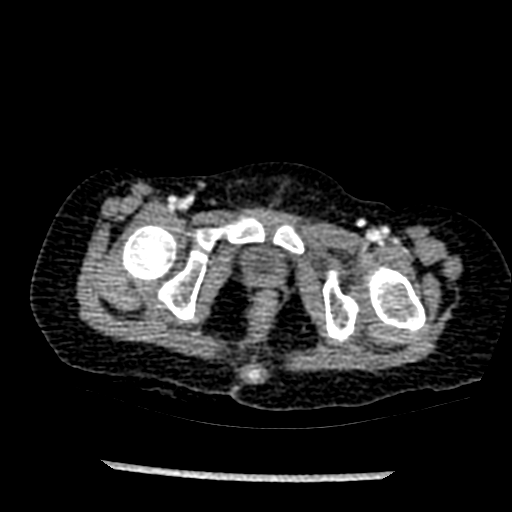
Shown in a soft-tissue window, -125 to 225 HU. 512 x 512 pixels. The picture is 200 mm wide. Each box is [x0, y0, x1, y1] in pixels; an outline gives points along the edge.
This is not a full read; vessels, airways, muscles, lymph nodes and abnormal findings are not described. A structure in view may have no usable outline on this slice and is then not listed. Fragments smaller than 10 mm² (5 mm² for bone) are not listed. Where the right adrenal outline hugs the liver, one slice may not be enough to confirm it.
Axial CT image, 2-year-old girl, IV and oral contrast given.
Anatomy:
| Structure | Location |
|---|---|
| Right proximal femur | [124, 226, 176, 278]; 3.4 cm² |
| Urinary bladder | [238, 245, 289, 282]; 2.5 cm² |
| Rectum | [251, 289, 277, 315] |
| Left proximal femur | [371, 268, 424, 329]; 3.7 cm² |
| Other bones | outline 195,250 204,254 207,258 204,263 205,271 195,297 193,316 189,319 181,319 159,298 158,293 165,283 173,279 185,269 191,257 191,252; [196, 229, 224, 250]; [228, 218, 264, 243]; [249, 370, 258, 380]; [273, 225, 303, 253]; [323, 272, 358, 340] |
| Skin surface | outline 256,162 303,164 327,174 363,198 395,206 441,206 464,214 482,226 510,258 511,272 506,304 510,309 481,372 460,387 407,393 359,407 264,411 242,407 229,397 216,393 189,392 141,379 97,377 69,365 54,352 34,317 30,284 48,227 60,205 81,182 112,168 133,168 155,174 208,174 |